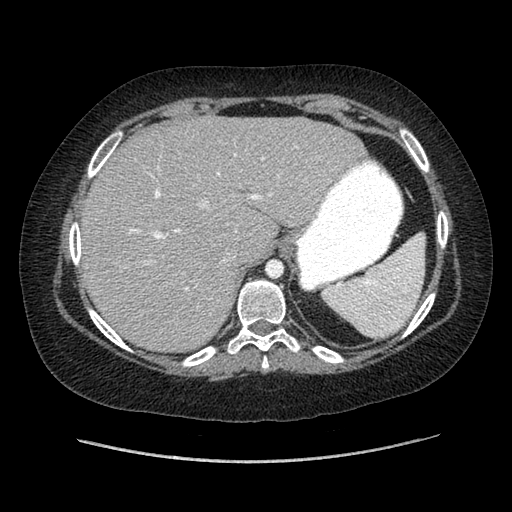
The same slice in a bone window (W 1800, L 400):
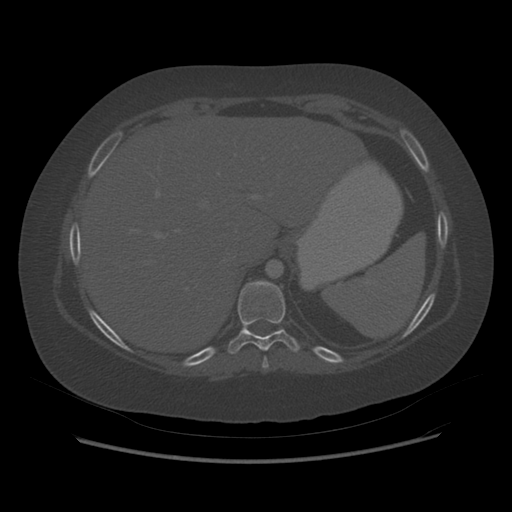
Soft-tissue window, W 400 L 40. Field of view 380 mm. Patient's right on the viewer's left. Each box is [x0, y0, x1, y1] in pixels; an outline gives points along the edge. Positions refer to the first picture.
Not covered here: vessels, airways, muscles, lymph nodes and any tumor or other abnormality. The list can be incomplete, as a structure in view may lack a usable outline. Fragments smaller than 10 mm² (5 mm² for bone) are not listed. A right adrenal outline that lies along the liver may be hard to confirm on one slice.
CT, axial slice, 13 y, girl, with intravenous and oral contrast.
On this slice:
Vertebral canal: outline 259,320 265,320 271,324 271,329 264,335 258,334 254,332 252,329 253,324
Esophagus: outline 282,235 289,235 293,238 292,252 291,255 287,258 282,258 280,256 276,245 277,238
Liver: outline 186,116 310,118 349,130 356,135 365,151 336,174 301,226 282,226 277,230 269,254 251,266 241,278 233,304 215,335 196,349 166,353 140,347 125,339 92,302 82,275 82,223 90,188 115,150 147,126
Spleen: outline 419,232 424,233 425,254 421,289 413,311 397,331 386,337 368,337 322,298 321,291 324,288 361,276
Stomach: outline 367,158 376,161 386,171 403,199 403,211 393,237 375,261 307,291 300,284 297,240 337,178 352,164
Bone: outline 74,224 77,225 80,233 80,255 77,263 75,263 72,259 69,249 69,234; outline 116,131 121,133 121,138 119,142 100,168 93,175 90,176 88,174 88,169 93,156 102,143; outline 90,310 95,312 118,335 122,342 130,350 121,347 107,337 93,321 90,315; outline 207,347 212,347 214,349 214,353 208,359 195,365 184,365 184,362 188,357; outline 257,281 269,282 279,289 285,307 284,314 277,323 258,318 248,324 246,328 260,336 283,329 297,343 299,348 296,351 283,341 276,340 266,350 248,342 234,353 229,352 228,346 230,342 238,336 244,326 238,313 240,293 247,284; [262, 357, 267, 367]; outline 317,346 327,348 335,352 342,359 342,361 335,363 326,361 313,350; outline 403,129 407,130 413,136 422,149 428,164 426,171 420,167 409,149 402,144 402,136 400,134 400,130; outline 431,294 434,295 433,301 427,313 409,333 403,336 416,313 427,297; outline 441,212 443,213 447,221 447,236 443,246 438,240 437,234 437,219
Body surface (skin): outline 297,64 356,66 392,78 429,107 462,153 483,198 493,257 487,306 465,352 442,376 417,391 341,413 293,421 229,423 140,410 127,411 98,405 71,391 50,372 36,349 24,308 19,271 26,208 56,149 94,105 116,88 144,74 185,66